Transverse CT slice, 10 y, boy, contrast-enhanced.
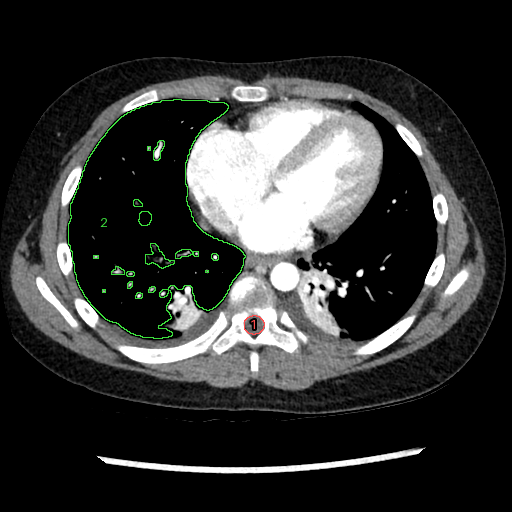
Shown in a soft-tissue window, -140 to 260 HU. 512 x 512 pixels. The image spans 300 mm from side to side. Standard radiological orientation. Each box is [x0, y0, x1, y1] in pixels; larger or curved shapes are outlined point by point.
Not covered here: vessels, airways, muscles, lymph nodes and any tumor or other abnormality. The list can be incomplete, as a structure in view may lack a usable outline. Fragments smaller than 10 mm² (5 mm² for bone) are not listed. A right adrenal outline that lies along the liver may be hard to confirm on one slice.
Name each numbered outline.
1: spinal canal
2: right lung
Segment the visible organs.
[{"structure": "spinal canal", "location": ["outline 252,315 259,316 264,322 263,329 259,333 248,333 244,329 244,320"]},
{"structure": "right lung", "location": ["outline 173,99 207,100 228,105 223,114 200,131 189,150 185,163 186,200 193,220 204,232 236,246 245,257 227,293 212,309 206,310 196,304 189,285 182,289 171,285 168,288 171,298 166,306 171,318 158,327 166,328 172,335 142,337 105,319 80,289 68,244 70,203 88,157 107,130 135,108 with a hole 160,140 164,145 160,157 155,160 153,151 with a hole 142,211 151,215 146,225 138,220 with a hole 151,243 158,247 165,259 174,262 162,268 153,262 146,263 145,255 153,253 with a hole 182,249 189,249 192,253 176,258 175,254"]},
{"structure": "left lung", "location": ["outline 357,104 380,116 413,153 425,177 435,219 435,251 415,298 390,325 363,339 355,338 330,308 331,295 344,300 349,288 357,283 349,277 333,275 327,267 333,265 330,261 322,262 315,258 361,216 376,193 384,171 382,134 with a hole 390,251 392,254 381,272 377,268 379,263 with a hole 359,267 364,268 364,275 354,278 353,274 with a hole 364,283 379,303 378,306 362,293"]},
{"structure": "heart", "location": ["outline 292,98 333,102 368,120 382,143 380,177 358,216 326,245 300,254 258,253 201,227 188,198 187,162 200,133 225,113 246,104"]},
{"structure": "esophagus", "location": ["outline 250,254 257,254 263,256 277,256 279,258 279,261 271,267 266,267 260,264 247,267 245,263"]},
{"structure": "skeleton", "location": ["outline 39,277 44,281 50,291 67,310 77,325 72,326 56,307 42,295 36,283 36,279", "outline 61,243 67,245 71,257 71,268 67,274 65,274 61,270 57,260 57,248", "outline 76,168 80,168 79,179 71,197 64,205 62,204 62,190 68,176", "outline 77,299 85,301 96,313 97,321 93,326 88,324 76,309 75,301", "outline 221,312 225,316 227,322 224,328 204,351 189,357 164,363 146,363 132,359 123,353 119,348 120,346 132,346 150,349 163,349 183,345 205,333 215,323", "outline 153,90 155,91 157,96 156,99 138,105 131,109 124,110 124,107 132,100", "outline 250,304 254,304 260,308 264,308 268,305 271,306 276,313 276,325 281,330 293,335 297,342 297,347 290,352 273,344 250,343 238,340 220,353 216,352 212,346 230,328 232,325 232,317 235,314 243,312 with a hole 249,315 259,315 265,324 262,332 254,340 243,329 243,322", "outline 245,278 254,278 257,281 255,288 250,291 249,290 240,300 233,301 231,298 231,291 238,282", "outline 239,86 261,87 265,90 265,97 261,100 240,100 233,95 235,88", "[250, 353, 258, 371]", "[281, 312, 294, 327]", "[296, 331, 306, 341]", "outline 411,316 413,316 413,320 408,328 394,341 372,353 357,353 360,348 400,321", "outline 398,125 403,126 417,140 421,149 420,155 417,154 403,139 397,129", "outline 442,254 444,257 444,268 442,274 434,285 429,285 425,282 426,276 435,259", "outline 438,194 441,194 445,198 448,208 448,215 443,223 436,218 434,212 433,200", "[445, 270, 467, 294]"]},
{"structure": "outer skin contour", "location": ["outline 155,56 220,62 266,62 313,56 370,58 391,64 418,79 450,107 475,144 493,183 503,225 506,261 501,297 492,321 477,349 446,383 411,401 337,415 184,410 97,393 55,374 22,347 14,335 1,298 0,240 1,213 26,144 44,113 73,84 107,66"]}]